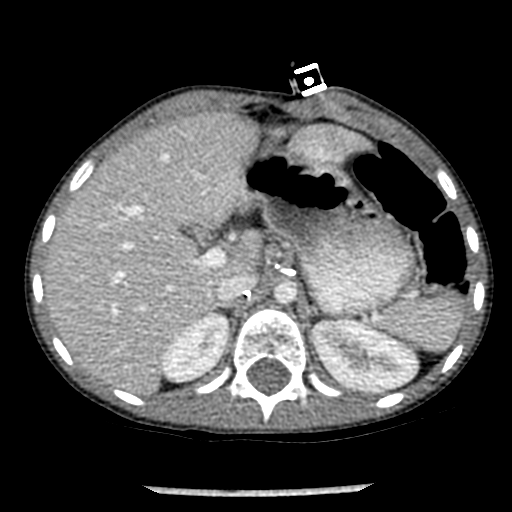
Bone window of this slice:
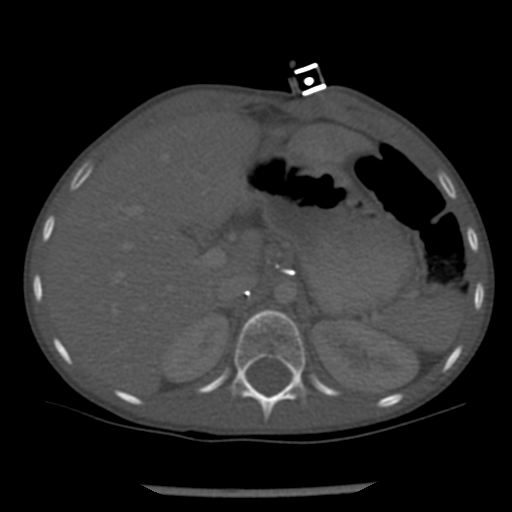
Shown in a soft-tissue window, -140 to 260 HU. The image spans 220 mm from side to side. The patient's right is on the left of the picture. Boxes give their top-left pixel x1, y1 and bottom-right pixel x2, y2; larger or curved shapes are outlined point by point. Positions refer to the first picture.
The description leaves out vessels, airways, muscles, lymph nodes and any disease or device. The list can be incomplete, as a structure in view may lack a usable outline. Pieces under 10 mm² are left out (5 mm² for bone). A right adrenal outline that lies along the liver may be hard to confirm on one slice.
Axial CT image, male, 5 years old, IV and oral contrast given.
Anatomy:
Liver: outline [208, 110, 241, 114, 259, 127, 259, 142, 243, 170, 250, 203, 246, 210, 231, 215, 215, 232, 197, 221, 185, 221, 179, 226, 182, 232, 191, 236, 197, 255, 212, 244, 234, 244, 248, 230, 258, 230, 260, 260, 257, 281, 231, 303, 204, 312, 173, 334, 161, 348, 155, 390, 149, 394, 135, 393, 93, 374, 59, 334, 46, 289, 52, 246, 67, 206, 119, 147, 157, 122]; x1=287 y1=124 x2=374 y2=162. The right kidney is at outline [210, 313, 224, 315, 229, 324, 225, 345, 219, 358, 207, 372, 194, 379, 185, 382, 168, 380, 162, 370, 162, 358, 166, 348, 180, 333]. Stomach: outline [268, 149, 280, 149, 298, 158, 343, 171, 406, 232, 413, 249, 415, 269, 400, 292, 386, 305, 355, 316, 320, 310, 296, 246, 288, 237, 265, 225, 262, 208, 246, 183, 248, 164, 255, 155]. Spinal canal: x1=249 y1=361 x2=288 y2=393. Left adrenal gland: x1=311 y1=303 x2=319 y2=316. Left kidney at outline [330, 320, 354, 320, 399, 342, 412, 351, 418, 360, 415, 375, 405, 384, 388, 390, 367, 391, 341, 383, 321, 362, 312, 338, 314, 326]. Large intestine: outline [377, 139, 391, 142, 405, 152, 438, 186, 457, 215, 471, 273, 467, 298, 454, 288, 402, 297, 418, 272, 416, 243, 409, 231, 362, 189, 347, 165, 348, 158, 354, 154, 372, 151]. The pancreas is at x1=374 y1=298 x2=420 y2=335. Spleen: x1=411 y1=292 x2=464 y2=350. Bones: x1=33 y1=274 x2=42 y2=301; x1=42 y1=215 x2=55 y2=241; x1=53 y1=338 x2=72 y2=364; x1=70 y1=162 x2=92 y2=190; x1=114 y1=390 x2=142 y2=405; x1=197 y1=368 x2=229 y2=393; outline [265, 309, 282, 312, 296, 324, 305, 352, 301, 380, 306, 390, 304, 397, 298, 395, 293, 400, 283, 399, 277, 402, 266, 419, 261, 406, 254, 398, 234, 396, 229, 388, 237, 373, 234, 353, 241, 329, 251, 316] with a hole [264, 356, 279, 359, 292, 374, 289, 383, 270, 396, 256, 390, 245, 375, 249, 366]; x1=310 y1=374 x2=339 y2=396; x1=376 y1=393 x2=403 y2=407; x1=438 y1=171 x2=456 y2=198; x1=442 y1=345 x2=462 y2=371; x1=466 y1=227 x2=478 y2=251; x1=473 y1=282 x2=484 y2=309. Skin surface: outline [204, 84, 277, 89, 289, 96, 322, 94, 331, 85, 353, 90, 408, 121, 453, 168, 473, 203, 487, 241, 492, 267, 492, 302, 485, 331, 474, 353, 453, 380, 431, 399, 398, 417, 349, 430, 306, 435, 218, 435, 164, 429, 125, 419, 86, 398, 52, 365, 32, 329, 24, 291, 26, 253, 44, 204, 72, 163, 127, 114, 167, 91].